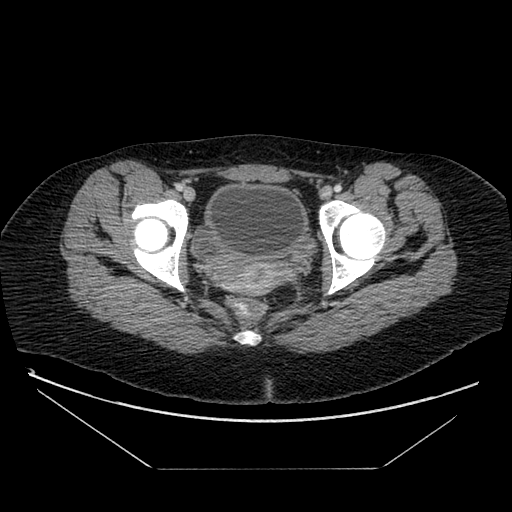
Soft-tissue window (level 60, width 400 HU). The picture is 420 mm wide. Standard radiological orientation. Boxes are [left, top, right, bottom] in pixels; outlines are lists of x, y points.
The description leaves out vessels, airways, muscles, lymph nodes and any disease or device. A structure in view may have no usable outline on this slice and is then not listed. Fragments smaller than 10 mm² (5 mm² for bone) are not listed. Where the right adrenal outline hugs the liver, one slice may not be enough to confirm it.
CT, axial slice, 13 y, female, IV and oral contrast given.
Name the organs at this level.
Right femoral head, gonads (ovaries), uterus and cervix, urinary bladder, rectum and left femoral head.
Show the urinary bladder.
Outline 236,183 286,188 302,203 307,230 288,255 267,260 241,259 227,254 217,244 206,224 205,209 219,188.
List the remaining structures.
Right femoral head: [135, 219, 166, 250]
Gonads (ovaries): [191, 226, 216, 255]; [293, 238, 316, 263]
Uterus and cervix: outline 216,256 243,262 287,261 295,270 296,277 294,281 281,285 260,296 228,291 217,286 203,272 204,264 210,258
Rectum: [225, 296, 267, 326]
Left femoral head: [340, 214, 384, 258]
Other bones: outline 169,199 181,204 187,214 186,232 178,258 178,277 183,290 170,285 143,268 134,253 136,248 141,248 149,254 154,254 173,245 176,238 176,230 164,219 146,219 144,217 134,219 131,216 139,205 157,203; [234, 331, 260, 345]; outline 334,200 340,200 355,206 360,211 349,217 343,216 339,220 331,235 334,250 338,254 350,259 366,259 372,256 374,261 366,272 347,285 329,293 328,291 332,283 332,263 330,251 320,226 319,212 323,205
Outer skin contour: outline 239,134 268,134 390,152 432,154 453,160 484,178 502,195 510,222 510,289 499,327 392,385 334,401 289,405 237,407 168,397 59,359 31,355 19,348 1,290 1,229 44,179 64,166 126,146